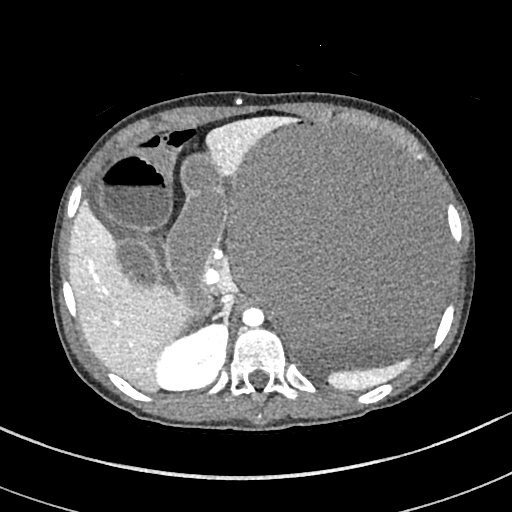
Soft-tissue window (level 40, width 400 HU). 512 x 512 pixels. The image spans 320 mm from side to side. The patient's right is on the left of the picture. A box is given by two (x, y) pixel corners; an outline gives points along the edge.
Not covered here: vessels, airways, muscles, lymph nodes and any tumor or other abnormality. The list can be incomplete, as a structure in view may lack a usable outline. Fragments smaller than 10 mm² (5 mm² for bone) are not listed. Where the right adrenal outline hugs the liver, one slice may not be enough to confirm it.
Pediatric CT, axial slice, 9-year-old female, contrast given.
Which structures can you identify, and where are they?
[{"structure": "liver", "location": ["outline (84, 201) (113, 237) (115, 260) (124, 276) (139, 288) (162, 287) (171, 291) (185, 307) (186, 318) (181, 330) (162, 347) (155, 362) (156, 390) (136, 387) (107, 367) (93, 352) (82, 330) (70, 279) (69, 254) (72, 231)", "outline (266, 117) (291, 117) (299, 119) (274, 127) (256, 139) (246, 150) (237, 169) (232, 174) (225, 176) (208, 147) (207, 137) (209, 133) (216, 128) (234, 122)", "outline (226, 256) (228, 257) (230, 276) (239, 290) (236, 292) (221, 293) (217, 285) (220, 280) (221, 264)"]},
{"structure": "small intestine", "location": ["outline (131, 156) (145, 160) (172, 182) (172, 213) (168, 221) (157, 229) (126, 229) (111, 221) (102, 210) (99, 198) (99, 179) (102, 172) (110, 164)", "(116, 238)-(160, 286)"]},
{"structure": "large intestine", "location": ["outline (187, 127) (195, 127) (199, 130) (196, 135) (178, 151) (174, 172) (171, 177) (168, 177) (150, 161) (139, 155) (131, 154) (116, 158) (121, 151) (147, 138) (167, 131)"]},
{"structure": "gallbladder", "location": ["outline (144, 233) (155, 236) (160, 240) (163, 249) (166, 271) (162, 272) (160, 270) (154, 252) (140, 237) (140, 235)"]},
{"structure": "right kidney", "location": ["outline (213, 324) (222, 324) (227, 328) (226, 356) (215, 379) (196, 389) (170, 390) (162, 387) (156, 379) (155, 369) (163, 349) (167, 345)"]},
{"structure": "duodenum", "location": ["outline (193, 153) (211, 156) (221, 175) (227, 200) (225, 222) (205, 269) (205, 285) (214, 300) (213, 310) (208, 316) (187, 308) (174, 284) (165, 254) (168, 234) (186, 203) (180, 168)"]},
{"structure": "right adrenal gland", "location": ["(212, 299)-(233, 324)"]},
{"structure": "stomach", "location": ["outline (308, 120) (363, 126) (387, 136) (409, 152) (443, 197) (457, 260) (453, 297) (424, 346) (412, 355) (391, 363) (331, 371) (321, 379) (305, 374) (292, 360) (261, 302) (234, 276) (228, 249) (229, 191) (246, 154) (274, 130)"]},
{"structure": "spinal canal", "location": ["(249, 370)-(269, 387)"]},
{"structure": "spleen", "location": ["outline (411, 357) (414, 359) (413, 361) (402, 372) (388, 381) (374, 387) (359, 390) (342, 390) (332, 386) (328, 381) (328, 376) (333, 373) (344, 371) (371, 370) (394, 364)"]},
{"structure": "skeleton", "location": ["(63, 282)-(75, 315)", "(68, 186)-(80, 216)", "outline (112, 373) (127, 382) (136, 391) (150, 399) (148, 401) (134, 399) (124, 393) (110, 379) (109, 374)", "(210, 373)-(227, 393)", "outline (255, 329) (272, 333) (279, 340) (284, 358) (283, 380) (295, 392) (294, 398) (290, 398) (275, 389) (268, 392) (264, 391) (270, 376) (268, 372) (261, 368) (256, 368) (247, 375) (248, 381) (254, 389) (252, 392) (239, 394) (232, 392) (231, 368) (236, 342) (243, 333)", "outline (292, 364) (312, 385) (314, 391) (309, 392) (302, 390) (294, 386) (289, 381) (286, 374) (289, 367)", "outline (387, 384) (391, 387) (391, 389) (382, 398) (369, 403) (359, 401) (359, 398) (364, 394) (381, 385)", "outline (450, 306) (453, 309) (450, 327) (441, 343) (435, 347) (434, 344) (437, 330) (445, 311)", "(448, 205)-(461, 240)"]},
{"structure": "outer skin contour", "location": ["outline (222, 91) (256, 94) (325, 92) (368, 100) (408, 120) (438, 155) (469, 212) (475, 242) (475, 276) (469, 313) (455, 353) (443, 370) (414, 396) (354, 419) (276, 433) (256, 435) (182, 429) (144, 421) (119, 409) (94, 391) (72, 367) (58, 335) (50, 293) (54, 225) (60, 200) (72, 174) (93, 145) (131, 113) (180, 96)"]}]